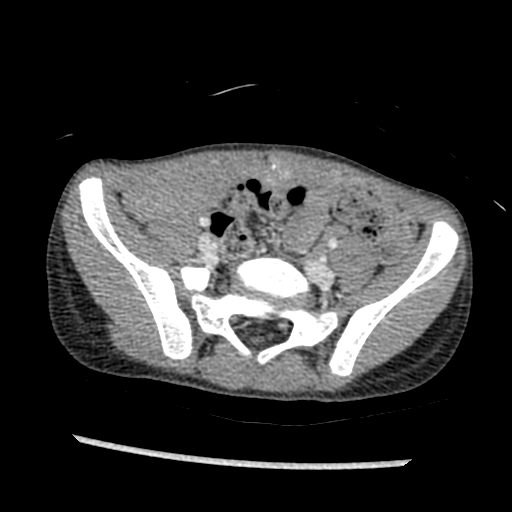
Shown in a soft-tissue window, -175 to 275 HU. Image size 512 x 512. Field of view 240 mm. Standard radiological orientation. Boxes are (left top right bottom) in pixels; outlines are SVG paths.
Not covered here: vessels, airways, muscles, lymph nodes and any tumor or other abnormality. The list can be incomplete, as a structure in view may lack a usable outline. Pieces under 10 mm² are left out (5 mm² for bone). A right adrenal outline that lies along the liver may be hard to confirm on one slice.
Pediatric CT, axial slice, 5-year-old male.
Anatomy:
Small intestine at outline M320 187L324 188L326 191L323 204L331 219L325 225L312 246L305 253L291 251L285 247L288 223L306 205L310 191L314 188Z. The large intestine is at outline M216 163L290 165L337 174L364 184L395 199L410 212L416 224L413 246L405 258L382 262L363 283L352 285L343 281L330 251L332 217L326 208L328 191L324 185H316L308 191L303 204L289 217L279 245L234 259L224 257L216 240L208 233L191 231L175 220L142 224L124 206V189L138 177Z. Bones at outline M92 177L101 180L105 210L122 244L148 265L166 271L173 283L176 302L187 318L191 330V350L186 357L175 359L164 353L156 322L143 294L135 285V280L87 224L82 211L79 185Z; outline M207 265L211 266L208 269L209 277L207 285L200 291L196 289H188L185 286L181 277V269L187 266L204 268Z; outline M195 294L214 300L220 299L228 294L245 296L248 299H260L267 302L270 306H273L274 311L266 312L264 316L236 313L228 318L229 326L234 334L249 351L247 355H244L223 335L205 332L202 329L196 311L192 306V296Z; outline M257 258H277L290 264L306 279L307 289L293 296L281 297L247 287L237 272L238 267L246 261Z; outline M299 309L307 312L315 318H318L327 312H334L336 314L337 324L323 339L313 345H298L284 349L264 363H260L257 358L262 351L284 343L288 340L292 332L294 326L293 321L287 317L281 316L279 312Z; outline M437 221L445 222L458 237L450 260L435 275L412 289L375 325L359 350L348 375L333 373L329 363L350 318L361 307L387 297L411 275L425 253L433 225Z. The skin surface is at outline M231 142L290 144L326 150L433 192L457 209L471 243V304L459 344L435 376L409 391L374 399L280 401L227 396L159 381L110 375L82 365L68 353L50 320L46 252L56 206L72 175L94 160L148 158L202 145Z.